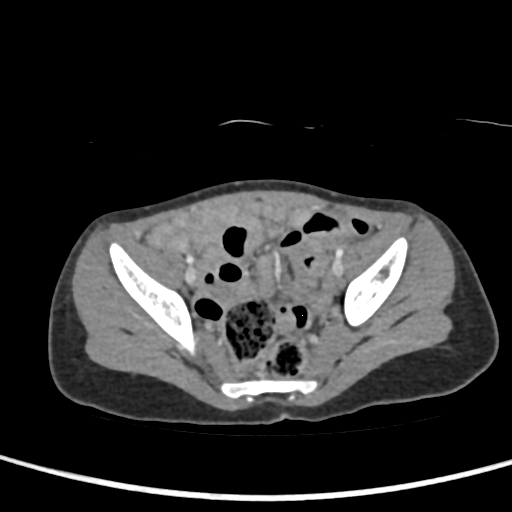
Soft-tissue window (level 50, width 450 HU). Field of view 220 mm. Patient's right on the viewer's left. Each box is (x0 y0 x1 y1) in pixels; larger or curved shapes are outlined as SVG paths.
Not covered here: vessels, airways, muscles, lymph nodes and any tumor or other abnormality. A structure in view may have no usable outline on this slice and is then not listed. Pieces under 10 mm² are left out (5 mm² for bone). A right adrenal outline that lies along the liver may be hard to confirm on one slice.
Axial CT image, 2-year-old girl, with contrast.
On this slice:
- Small intestine: outline M238 202L297 204L309 206L310 212L301 224L289 226L267 239L242 262L243 267L250 270L261 256L270 253L276 282L275 295L270 299L249 297L233 303L225 310L221 325H218L200 317L191 306L198 279L196 258L192 254L181 255L154 248L145 237L155 226L178 216Z
- Large intestine: outline M316 211L361 218L370 222L374 230L369 237L335 248L331 273L342 278L345 285L333 303L313 319L309 329L299 338L277 327L276 308L282 298V263L277 245L287 229L300 227Z
- Rectum: outline M252 299L268 303L273 309L275 328L292 335L306 349L307 362L296 376L277 379L254 367L238 366L232 359L225 340L224 318L231 307Z
- Bones: outline M113 243L117 244L152 279L174 291L183 300L190 317L194 341L193 352L183 347L164 330L124 287L116 273L110 255V247Z; (222 380 316 397); outline M399 238H403L406 241L407 248L398 280L386 298L367 319L357 325H352L348 321L344 310L348 286Z
- Skin surface: outline M251 179L290 180L355 196L402 200L437 217L463 246L491 306L497 327V348L489 365L465 386L438 397L372 407L322 421L261 426H205L132 420L87 407L66 396L50 370L49 314L61 270L84 230L111 212L159 202L225 182Z